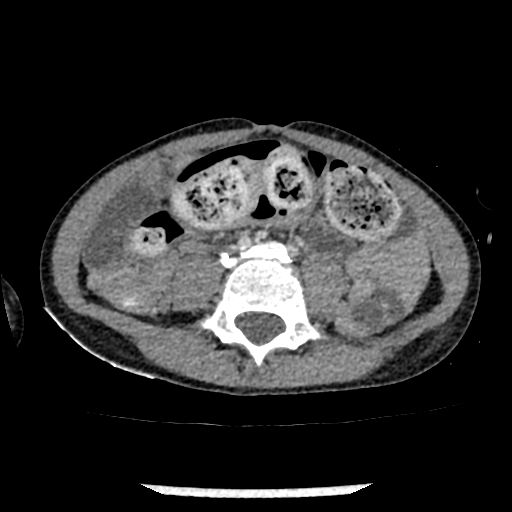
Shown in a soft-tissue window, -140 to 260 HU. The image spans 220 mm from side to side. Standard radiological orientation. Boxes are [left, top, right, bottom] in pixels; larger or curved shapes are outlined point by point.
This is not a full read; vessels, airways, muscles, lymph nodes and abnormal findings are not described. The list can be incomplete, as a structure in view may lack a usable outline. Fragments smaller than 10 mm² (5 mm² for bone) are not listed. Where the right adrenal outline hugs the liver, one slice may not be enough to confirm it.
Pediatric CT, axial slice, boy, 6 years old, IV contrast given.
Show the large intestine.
Outline 164,261 173,262 174,268 165,302 160,311 154,315 146,316 123,310 92,290 87,284 87,277 93,272 107,273 144,268; outline 257,138 280,139 298,148 309,148 375,170 391,185 401,202 402,212 396,227 377,240 352,238 331,222 320,197 308,216 293,227 250,225 218,231 198,230 148,257 138,256 128,248 128,238 136,224 151,212 167,207 172,180 183,166 217,148; outline 341,304 347,305 351,319 359,326 365,328 369,332 368,335 352,336 344,335 337,332 335,328 335,315 338,307.
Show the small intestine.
Outline 192,151 200,153 173,173 168,195 160,200 157,207 135,222 125,241 128,251 138,258 160,254 162,257 146,265 103,271 88,269 81,257 82,242 94,214 112,190 157,158 169,158; outline 406,206 414,209 427,247 429,278 412,309 399,321 375,332 353,317 348,300 353,280 345,267 308,255 300,228 308,219 319,217 360,246 379,242 393,233.
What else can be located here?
- Bones: outline 254,259 268,259 277,263 298,281 307,321 319,334 319,337 309,338 295,349 270,349 259,364 243,344 223,342 210,328 202,325 214,314 223,299 230,275 241,264 with a hole 250,310 279,315 285,322 285,331 266,344 254,345 233,322 239,313
- Skin surface: outline 219,118 236,118 268,127 317,122 352,134 420,178 461,217 479,253 479,292 465,332 438,363 402,381 377,387 294,395 216,393 152,379 111,365 79,345 49,315 40,292 40,257 50,225 66,201 91,176 127,152 180,128